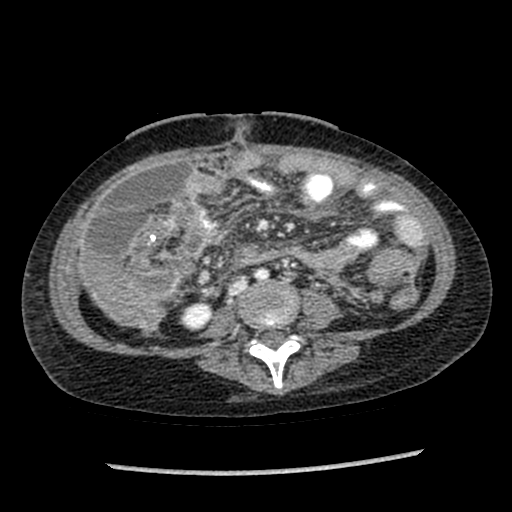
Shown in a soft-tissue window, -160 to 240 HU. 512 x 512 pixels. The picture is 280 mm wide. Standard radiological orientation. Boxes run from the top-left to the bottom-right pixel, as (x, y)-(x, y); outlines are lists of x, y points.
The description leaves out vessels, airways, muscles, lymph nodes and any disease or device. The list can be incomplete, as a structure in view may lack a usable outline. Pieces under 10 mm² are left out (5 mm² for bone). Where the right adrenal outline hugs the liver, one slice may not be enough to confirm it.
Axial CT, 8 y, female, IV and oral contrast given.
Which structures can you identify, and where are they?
| Organ or tissue | Where |
|---|---|
| Right kidney | (182, 303)-(211, 329); 1.8 cm² |
| Bones | outline (292, 336) (296, 337) (295, 341) (299, 344) (299, 347) (286, 358) (281, 372) (282, 385) (281, 387) (276, 387) (274, 384) (271, 370) (268, 365) (261, 358) (251, 354) (249, 349) (253, 345) (252, 342) (254, 341) (257, 344) (262, 344) (272, 351) (276, 352) (285, 342) (292, 339) |
| Skin surface | outline (250, 112) (291, 112) (319, 118) (393, 152) (441, 188) (471, 224) (489, 265) (491, 307) (480, 338) (459, 359) (420, 385) (362, 403) (301, 413) (254, 418) (172, 417) (96, 405) (64, 392) (48, 377) (34, 356) (22, 321) (21, 293) (26, 262) (50, 210) (88, 165) (142, 126) (182, 114) |